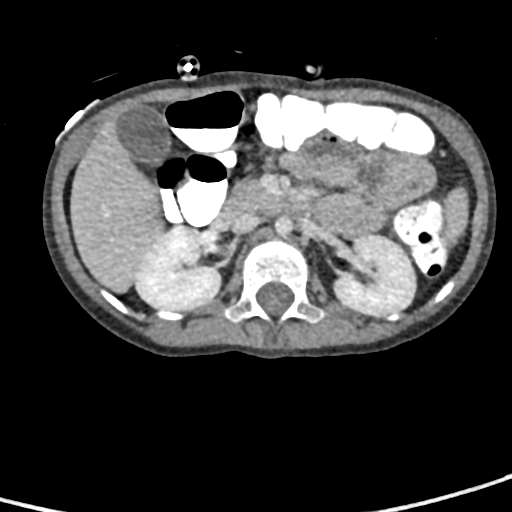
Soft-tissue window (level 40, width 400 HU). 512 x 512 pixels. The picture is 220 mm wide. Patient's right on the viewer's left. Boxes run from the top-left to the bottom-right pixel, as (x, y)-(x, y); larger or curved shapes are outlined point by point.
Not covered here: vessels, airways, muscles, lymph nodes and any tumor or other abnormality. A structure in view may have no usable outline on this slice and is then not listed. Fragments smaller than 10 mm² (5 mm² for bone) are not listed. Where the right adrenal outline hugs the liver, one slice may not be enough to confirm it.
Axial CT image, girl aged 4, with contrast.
Anatomy:
[{"structure": "spinal canal", "location": ["(257, 283)-(293, 317)"]},
{"structure": "liver", "location": ["outline (110, 120) (113, 120) (113, 130) (120, 146) (134, 165) (156, 185) (164, 219) (163, 232) (139, 260) (133, 280) (123, 293) (107, 289) (88, 271) (74, 240) (70, 216) (72, 184) (80, 161) (94, 137)"], "area": "about 19.3 cm² on this slice"},
{"structure": "gallbladder", "location": ["outline (138, 104) (145, 104) (158, 112) (163, 118) (171, 136) (170, 150) (164, 161) (158, 166) (149, 166) (137, 161) (122, 145) (115, 130) (118, 116) (124, 110)"], "area": "about 4.8 cm² on this slice"},
{"structure": "spleen", "location": ["(443, 187)-(468, 247)"], "area": "about 2.2 cm² on this slice"},
{"structure": "pancreas", "location": ["(232, 176)-(261, 196)"]},
{"structure": "duodenum", "location": ["outline (263, 195) (277, 196) (291, 202) (310, 203) (313, 206) (313, 210) (304, 211) (302, 213) (283, 213) (272, 219) (253, 213) (242, 213) (230, 224) (227, 231) (215, 231) (210, 228) (213, 220) (222, 210) (224, 201) (228, 197) (256, 198)"], "area": "about 3.4 cm² on this slice"},
{"structure": "small intestine", "location": ["outline (324, 132) (372, 153) (382, 150) (427, 158) (436, 169) (437, 182) (427, 193) (398, 206) (378, 230) (345, 239) (313, 216) (316, 199) (322, 194) (345, 193) (342, 185) (322, 186) (286, 172) (263, 170) (269, 152) (299, 153) (308, 141)"], "area": "about 18.2 cm² on this slice"},
{"structure": "large intestine", "location": ["outline (228, 88) (236, 89) (242, 95) (245, 112) (235, 140) (237, 162) (229, 176) (220, 209) (205, 227) (171, 223) (166, 219) (155, 178) (157, 169) (168, 159) (173, 147) (164, 107) (169, 102)", "outline (264, 93) (402, 110) (430, 126) (435, 135) (435, 147) (429, 155) (384, 148) (371, 150) (325, 129) (308, 139) (298, 151) (271, 147) (262, 140) (254, 123) (257, 99)", "outline (426, 199) (436, 200) (443, 207) (444, 220) (441, 238) (449, 251) (443, 272) (434, 278) (427, 277) (419, 269) (392, 224) (396, 213) (402, 206)"], "area": "about 36.1 cm² on this slice"},
{"structure": "right kidney", "location": ["outline (178, 225) (192, 230) (199, 240) (199, 249) (184, 257) (173, 271) (178, 273) (198, 267) (211, 267) (219, 273) (220, 285) (213, 298) (195, 309) (166, 311) (156, 309) (144, 301) (137, 291) (135, 274) (152, 246)"], "area": "about 8.9 cm² on this slice"},
{"structure": "left kidney", "location": ["outline (367, 235) (379, 235) (397, 243) (409, 257) (416, 275) (416, 290) (409, 306) (386, 317) (374, 317) (351, 309) (337, 299) (333, 290) (334, 282) (340, 277) (367, 285) (379, 281) (379, 272) (363, 262) (352, 246) (356, 238)"], "area": "about 8.2 cm² on this slice"},
{"structure": "skeleton", "location": ["(102, 291)-(126, 312)", "(159, 311)-(181, 319)", "outline (271, 241) (280, 241) (293, 247) (304, 260) (307, 302) (301, 301) (297, 305) (297, 311) (308, 318) (291, 316) (282, 319) (282, 316) (294, 302) (295, 294) (287, 284) (280, 280) (280, 275) (276, 273) (275, 279) (262, 284) (255, 293) (255, 300) (267, 318) (253, 315) (234, 321) (226, 316) (226, 310) (229, 310) (229, 315) (233, 319) (251, 310) (251, 302) (248, 299) (240, 301) (244, 290) (245, 261) (255, 247)", "(436, 282)-(453, 301)"]},
{"structure": "outer skin contour", "location": ["outline (236, 70) (287, 74) (314, 81) (353, 76) (390, 82) (440, 100) (469, 123) (485, 151) (493, 176) (497, 204) (495, 233) (479, 280) (444, 321) (394, 347) (357, 355) (258, 357) (244, 353) (215, 353) (174, 357) (125, 341) (101, 325) (72, 296) (54, 266) (42, 223) (44, 180) (56, 142) (74, 120) (104, 96) (161, 78) (191, 80) (211, 72)"]}]